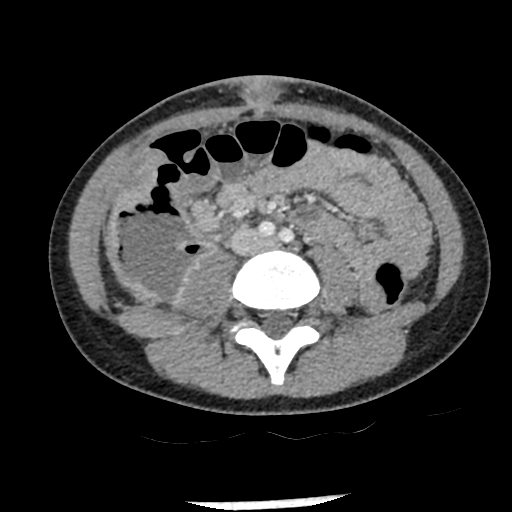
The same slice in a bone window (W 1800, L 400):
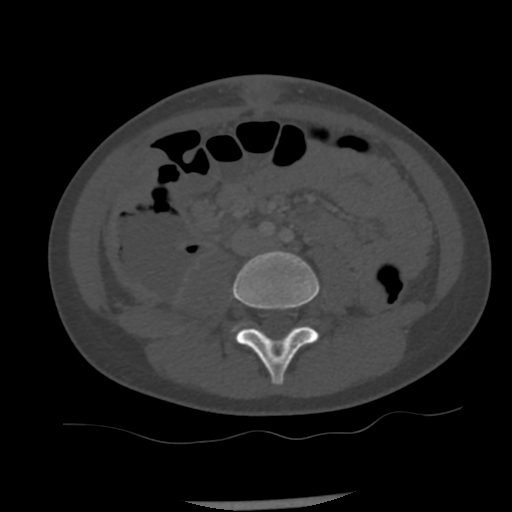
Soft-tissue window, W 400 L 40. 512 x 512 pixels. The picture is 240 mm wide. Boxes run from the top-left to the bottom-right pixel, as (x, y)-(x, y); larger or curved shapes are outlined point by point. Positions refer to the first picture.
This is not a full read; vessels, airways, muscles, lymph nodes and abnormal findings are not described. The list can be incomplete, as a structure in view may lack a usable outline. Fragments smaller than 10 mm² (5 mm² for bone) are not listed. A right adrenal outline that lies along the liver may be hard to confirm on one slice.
Transverse CT slice, 7-year-old female, with intravenous contrast.
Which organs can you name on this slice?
Small bowel and large bowel.
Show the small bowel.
Outline (256, 118) (276, 118) (294, 123) (311, 141) (357, 154) (381, 155) (391, 160) (418, 196) (431, 222) (433, 243) (424, 271) (410, 279) (398, 261) (383, 259) (357, 279) (348, 259) (337, 246) (310, 243) (290, 221) (292, 209) (312, 204) (325, 208) (357, 232) (369, 229) (364, 220) (356, 218) (313, 188) (291, 194) (274, 193) (262, 197) (253, 207) (234, 210) (231, 213) (231, 230) (222, 241) (216, 242) (204, 235) (192, 219) (189, 207) (196, 200) (213, 196) (221, 186) (218, 168) (204, 145) (204, 139) (211, 133) (231, 130) (239, 120); area 45.5 cm².
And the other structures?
Large bowel: outline (183, 127) (195, 127) (201, 131) (203, 146) (218, 173) (218, 183) (199, 194) (190, 203) (188, 211) (197, 229) (219, 247) (193, 264) (174, 302) (167, 306) (145, 298) (118, 278) (106, 256) (103, 235) (112, 203) (133, 159) (154, 136); outline (309, 125) (324, 126) (333, 130) (357, 132) (366, 136) (372, 141) (374, 145) (374, 150) (372, 153) (363, 154) (350, 149) (341, 149) (316, 140) (309, 139) (307, 136) (307, 127); (358, 260)-(406, 314); area 37.2 cm²
Bone: outline (272, 252) (284, 252) (297, 256) (311, 269) (319, 285) (319, 290) (312, 299) (296, 307) (258, 308) (247, 305) (233, 296) (232, 287) (243, 266) (258, 254); outline (299, 326) (309, 326) (314, 329) (319, 336) (314, 342) (304, 344) (296, 351) (283, 373) (283, 381) (280, 384) (272, 382) (270, 373) (258, 355) (250, 347) (238, 343) (235, 339) (236, 334) (241, 329) (255, 328) (272, 340) (280, 340) (293, 328)
Body surface (skin): outline (247, 75) (312, 80) (374, 105) (414, 132) (445, 160) (478, 210) (487, 237) (490, 280) (477, 322) (464, 341) (440, 364) (381, 397) (332, 411) (291, 415) (236, 415) (197, 409) (137, 391) (102, 373) (80, 352) (60, 317) (50, 280) (50, 232) (60, 200) (84, 162) (118, 128) (161, 100) (200, 84)